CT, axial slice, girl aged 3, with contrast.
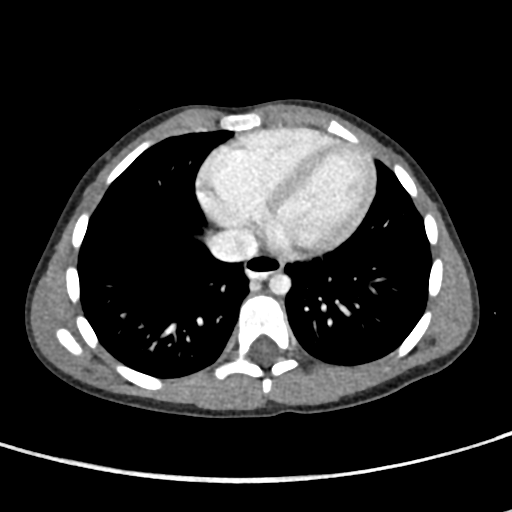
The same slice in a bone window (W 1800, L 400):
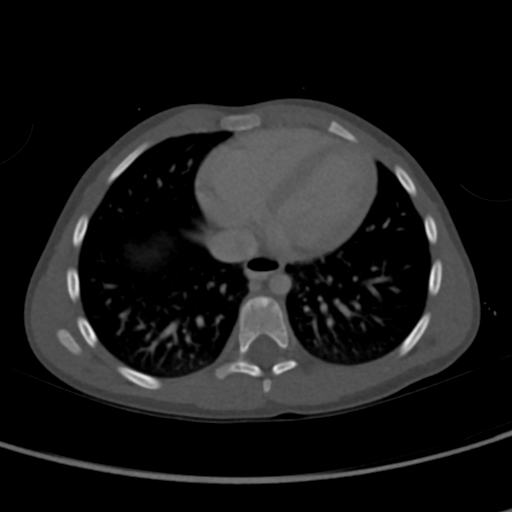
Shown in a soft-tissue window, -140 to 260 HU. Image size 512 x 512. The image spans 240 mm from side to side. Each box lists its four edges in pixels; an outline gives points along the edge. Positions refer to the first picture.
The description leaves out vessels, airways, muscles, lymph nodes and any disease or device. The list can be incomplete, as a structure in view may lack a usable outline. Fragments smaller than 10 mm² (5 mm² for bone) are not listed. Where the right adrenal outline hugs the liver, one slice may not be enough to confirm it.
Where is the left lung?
Outline (377, 161) (393, 172) (423, 220) (432, 259) (427, 302) (411, 331) (388, 354) (358, 365) (331, 364) (309, 354) (290, 327) (285, 296) (291, 280) (284, 266) (320, 256) (350, 236) (362, 221) (376, 192); area 40.1 cm².
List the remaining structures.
- Right lung: outline (218, 131) (226, 131) (230, 135) (209, 151) (195, 174) (193, 192) (202, 221) (199, 231) (191, 236) (217, 260) (240, 264) (247, 279) (247, 293) (241, 300) (237, 319) (223, 348) (211, 363) (173, 377) (144, 373) (108, 351) (84, 313) (78, 274) (82, 242) (90, 218) (109, 187) (141, 154) (167, 138) with a hole (174, 321) (177, 324) (175, 334) (161, 338) (163, 330); area 60.3 cm²
- Heart: outline (285, 127) (316, 130) (357, 146) (371, 159) (375, 176) (371, 202) (353, 231) (319, 255) (294, 260) (270, 251) (251, 228) (216, 225) (204, 211) (195, 187) (203, 162) (218, 146) (254, 132); area 38.9 cm²
- Esophagus: left=244, top=254, right=282, bottom=281; area 1.7 cm²
- Right nipple area: left=101, top=150, right=113, bottom=162
- Bone: left=57, top=329, right=81, bottom=354; left=66, top=268, right=79, bottom=301; left=72, top=214, right=87, bottom=247; left=77, top=317, right=97, bottom=347; outline (145, 142) (147, 142) (148, 145) (116, 177) (108, 182) (107, 178) (114, 168) (127, 155); outline (118, 366) (123, 366) (155, 378) (159, 381) (161, 386) (157, 389) (143, 388) (124, 377) (117, 370); outline (256, 296) (267, 296) (278, 303) (288, 331) (287, 347) (281, 348) (271, 337) (261, 333) (251, 342) (243, 355) (243, 359) (256, 365) (262, 374) (251, 376) (246, 373) (233, 372) (221, 379) (216, 376) (216, 370) (234, 362) (240, 356) (238, 334) (241, 309) (250, 298); left=222, top=114, right=259, bottom=130; left=264, top=380, right=270, bottom=391; left=272, top=360, right=297, bottom=375; left=328, top=121, right=357, bottom=142; left=394, top=165, right=416, bottom=196; outline (428, 312) (430, 314) (430, 320) (425, 331) (417, 342) (405, 354) (400, 355) (399, 350) (403, 342) (421, 318); left=425, top=214, right=437, bottom=243; left=429, top=260, right=442, bottom=295
- Body surface (skin): outline (284, 99) (318, 101) (361, 118) (401, 146) (431, 182) (461, 241) (478, 292) (477, 328) (463, 352) (439, 371) (348, 411) (326, 415) (288, 413) (247, 421) (187, 419) (125, 407) (84, 393) (50, 371) (36, 355) (28, 338) (26, 296) (52, 231) (87, 170) (129, 131) (167, 110) (188, 105) (244, 106)